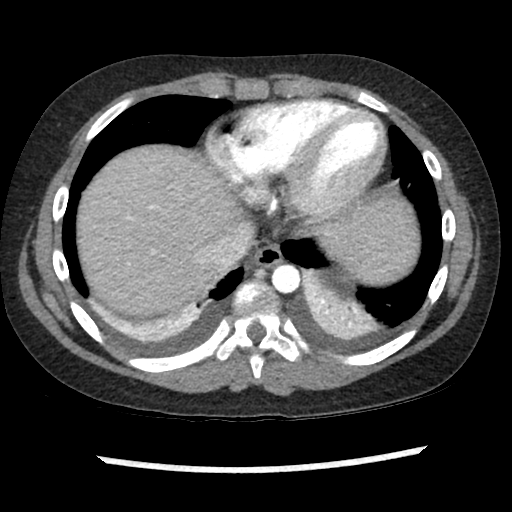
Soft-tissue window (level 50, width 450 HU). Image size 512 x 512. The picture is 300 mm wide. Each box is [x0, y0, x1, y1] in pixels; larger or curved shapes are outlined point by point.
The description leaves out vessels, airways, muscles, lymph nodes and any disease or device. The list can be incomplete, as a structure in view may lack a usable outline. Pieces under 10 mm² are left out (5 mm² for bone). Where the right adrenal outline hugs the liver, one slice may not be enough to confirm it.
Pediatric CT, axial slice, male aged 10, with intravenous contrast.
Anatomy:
Right lung: outline 174,94 226,100 229,106 203,128 191,145 165,141 133,145 114,154 92,175 79,193 75,208 75,251 85,285 85,289 80,291 72,282 62,242 70,188 80,162 90,143 120,114 150,98; outline 239,268 242,270 242,275 241,279 235,287 223,297 216,298 211,296 211,292 218,286 218,284 232,271 237,270. Liver: outline 151,144 198,150 232,187 249,198 262,224 247,252 196,297 168,313 131,319 109,309 92,293 78,256 76,216 85,188 109,160 126,150; outline 382,188 395,190 409,201 418,224 420,246 417,260 408,274 378,287 346,274 304,232 307,228 329,222 366,194. The heart is at outline 322,97 346,100 375,113 387,131 387,160 377,180 342,211 320,223 287,228 220,172 202,149 202,134 216,119 245,106. Spinal canal at [246, 321, 266, 340]. Esophagus: [252, 244, 282, 269]. Left lung: [282, 241, 323, 266]; outline 391,127 398,128 419,153 435,189 441,220 441,253 433,278 415,312 395,324 387,321 386,315 375,315 358,295 360,290 381,292 407,280 416,271 424,249 420,214 407,191 412,183 409,181 403,185 400,176 392,174 395,166 390,145. Bones: [52, 187, 67, 220]; [52, 250, 68, 280]; outline 72,302 77,304 91,318 97,327 101,341 95,339 90,335 77,320 72,311; outline 124,100 129,100 127,105 97,133 89,139 87,139 86,138 88,132 93,124 106,111; outline 223,320 225,320 227,323 229,330 210,355 207,355 182,367 161,372 146,371 130,363 130,360 137,358 163,358 189,352 207,341 213,335; outline 272,312 279,320 279,333 295,343 299,353 294,360 292,361 287,359 271,347 261,348 259,346 267,332 265,326 261,323 258,317 252,319 246,327 246,335 251,341 250,346 237,344 226,358 220,359 217,356 220,346 234,334 236,330 234,324 237,320 251,317 255,313 269,314; [236, 284, 259, 304]; [250, 355, 263, 377]; outline 287,320 289,320 295,328 299,338 306,345 306,349 300,346 297,339 284,329 284,324; outline 411,331 414,331 414,333 404,345 379,361 363,365 350,364 344,361 350,356 369,352; [358, 92, 387, 111]; outline 427,150 435,156 439,163 441,169 441,176 439,178 431,174 424,161 423,154; outline 444,266 447,268 445,282 438,297 432,302 428,294 430,286 437,273; [442, 210, 455, 239]. The skin surface is at outline 155,54 361,56 410,75 434,91 454,111 471,136 491,182 499,218 500,260 491,307 481,334 466,360 449,379 410,401 329,417 178,417 92,399 55,378 31,355 16,334 1,298 1,214 22,153 43,114 73,83 109,64.